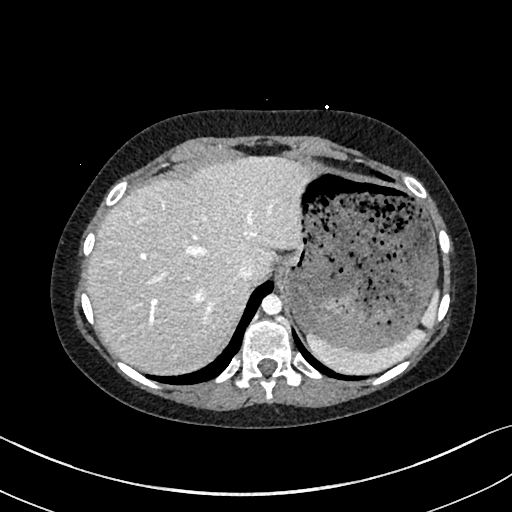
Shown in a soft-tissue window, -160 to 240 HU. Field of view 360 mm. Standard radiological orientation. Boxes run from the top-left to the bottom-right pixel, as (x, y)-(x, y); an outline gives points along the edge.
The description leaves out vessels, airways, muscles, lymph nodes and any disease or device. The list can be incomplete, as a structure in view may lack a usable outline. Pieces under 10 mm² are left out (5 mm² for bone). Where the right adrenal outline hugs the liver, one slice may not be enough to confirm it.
Axial CT, 13-year-old male, contrast given.
Anatomy:
The liver is at outline (261, 156) (298, 163) (308, 172) (299, 191) (297, 248) (273, 250) (276, 256) (273, 271) (248, 291) (225, 341) (204, 365) (180, 374) (159, 374) (142, 371) (120, 359) (98, 327) (89, 287) (94, 245) (109, 213) (128, 194) (145, 186); 160.7 cm². The right lung is at outline (267, 280) (273, 283) (272, 291) (263, 298) (247, 326) (238, 352) (217, 376) (208, 381) (190, 385) (162, 383) (153, 378) (153, 376) (184, 374) (197, 370) (209, 363) (228, 343) (250, 294) (257, 286); 10.6 cm². Spinal canal: (258, 358)-(275, 374). The stomach is at outline (318, 172) (334, 172) (405, 190) (422, 203) (431, 218) (437, 258) (433, 291) (417, 323) (393, 343) (368, 351) (340, 347) (302, 328) (296, 321) (285, 278) (301, 243) (301, 191) (305, 182); 106.2 cm². Left lung: outline (297, 341) (299, 341) (300, 344) (322, 366) (324, 366) (334, 374) (328, 374) (317, 369) (303, 355) (299, 349); 1.3 cm². Spleen at outline (414, 329) (418, 329) (425, 334) (420, 344) (411, 354) (384, 369) (366, 374) (345, 374) (335, 370) (314, 353) (306, 337) (309, 333) (337, 348) (367, 353) (399, 342); outline (436, 288) (438, 289) (437, 310) (433, 321) (433, 325) (430, 328) (423, 324) (420, 320) (430, 304); 14.1 cm². Bones at outline (83, 294) (87, 296) (90, 302) (93, 315) (92, 322) (88, 320) (82, 307) (81, 300); (84, 234)-(94, 254); outline (123, 182) (125, 183) (125, 189) (121, 197) (115, 203) (109, 205) (106, 202) (109, 193) (117, 185); outline (119, 363) (123, 363) (129, 366) (152, 382) (156, 387) (151, 387) (130, 377) (120, 368) (118, 365); outline (234, 358) (239, 361) (239, 364) (236, 367) (236, 369) (229, 377) (223, 381) (217, 381) (217, 378) (228, 367); outline (263, 321) (280, 325) (287, 332) (291, 355) (289, 365) (299, 375) (298, 384) (289, 384) (288, 379) (284, 375) (274, 376) (273, 373) (278, 363) (271, 357) (264, 357) (257, 363) (257, 368) (261, 375) (259, 377) (249, 378) (247, 380) (247, 386) (240, 387) (236, 383) (243, 378) (243, 351) (246, 333) (253, 324); (261, 381)-(274, 398); outline (298, 353) (311, 367) (319, 373) (320, 377) (310, 377) (300, 368) (296, 367) (294, 359); outline (404, 362) (407, 362) (408, 364) (401, 372) (385, 381) (380, 383) (374, 383) (375, 380) (386, 372); outline (406, 178) (412, 178) (418, 182) (425, 191) (425, 196) (421, 197) (416, 195) (406, 184); (438, 295)-(449, 319); (439, 231)-(449, 251). Skin surface at outline (322, 109) (368, 116) (400, 132) (429, 161) (457, 204) (473, 244) (477, 290) (469, 334) (453, 365) (439, 377) (377, 407) (329, 421) (269, 429) (173, 421) (130, 407) (97, 386) (75, 365) (60, 341) (52, 313) (50, 282) (62, 232) (102, 167) (136, 134) (181, 114) (204, 110).